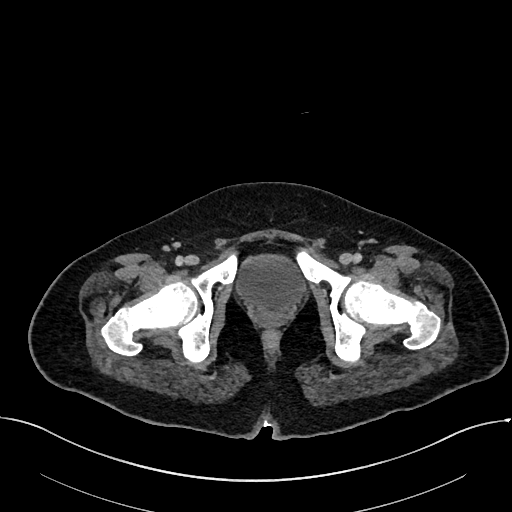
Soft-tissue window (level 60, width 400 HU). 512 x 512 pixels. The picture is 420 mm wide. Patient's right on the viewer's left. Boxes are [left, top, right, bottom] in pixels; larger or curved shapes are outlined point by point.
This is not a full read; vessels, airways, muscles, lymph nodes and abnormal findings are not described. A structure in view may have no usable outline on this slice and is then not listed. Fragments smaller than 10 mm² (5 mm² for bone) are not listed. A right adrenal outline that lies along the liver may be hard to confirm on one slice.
Transverse CT slice, male aged 15, with contrast.
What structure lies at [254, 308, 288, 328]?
Prostate gland.
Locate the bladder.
Outline 266,253 288,257 296,264 304,278 304,294 290,305 284,307 252,305 238,294 236,282 243,263 254,255.
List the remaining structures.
- Rectum: [261, 330, 280, 347]
- Upper right femur: outline 179,281 186,284 197,297 197,311 190,321 172,327 137,329 131,339 141,344 142,349 134,356 120,355 108,348 100,330 120,307 131,307 152,296 164,286
- Upper left femur: outline 358,280 377,283 392,294 407,300 421,302 428,310 441,318 437,337 422,349 410,350 402,342 412,335 410,325 406,321 395,324 372,324 354,320 346,311 344,297 348,287
- Remaining bones: outline 232,255 236,258 236,269 233,280 230,283 216,281 210,289 213,312 208,331 209,352 202,360 196,362 191,361 184,354 182,339 178,331 198,314 204,312 203,300 192,283 192,280; outline 301,252 305,252 316,261 349,279 348,284 337,301 337,311 340,314 345,314 365,330 359,342 359,356 353,361 342,359 336,353 336,330 330,311 332,286 325,279 314,282 304,275 297,260 297,256
- Body surface (skin): outline 246,182 290,182 330,192 394,218 460,254 481,277 499,309 510,338 510,354 503,366 482,381 414,409 396,411 337,433 289,439 279,439 268,431 260,431 245,439 233,439 185,427 153,425 85,395 63,389 38,370 28,345 30,323 48,287 69,264 109,240 201,196